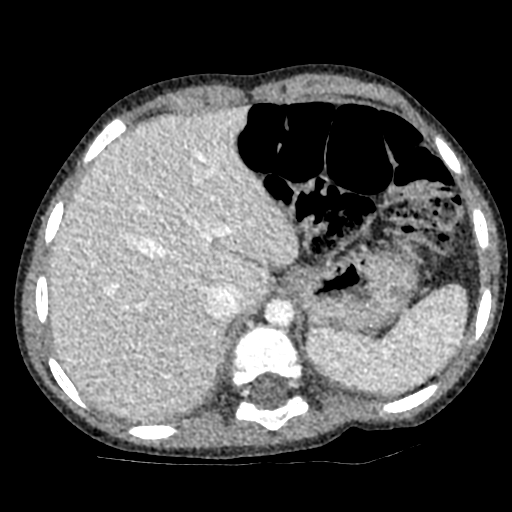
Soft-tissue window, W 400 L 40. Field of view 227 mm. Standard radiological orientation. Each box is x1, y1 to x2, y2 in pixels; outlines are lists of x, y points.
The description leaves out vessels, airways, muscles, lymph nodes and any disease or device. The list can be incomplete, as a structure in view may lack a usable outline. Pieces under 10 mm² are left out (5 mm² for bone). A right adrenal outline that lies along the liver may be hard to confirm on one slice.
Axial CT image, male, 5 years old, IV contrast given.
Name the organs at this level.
Spinal canal, esophagus, liver, spleen, stomach and large intestine.
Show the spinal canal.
At x1=247 y1=373 x2=291 y2=409.
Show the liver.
Outline [238, 105, 245, 106, 246, 114, 234, 134, 233, 150, 293, 232, 297, 247, 295, 259, 289, 264, 272, 264, 260, 296, 228, 325, 217, 377, 197, 409, 157, 423, 135, 422, 106, 413, 87, 401, 75, 387, 60, 363, 52, 339, 47, 263, 68, 201, 100, 153, 134, 125, 155, 116, 184, 116].
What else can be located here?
Esophagus: x1=281 y1=267 x2=303 y2=293
Spleen: outline [447, 283, 459, 284, 467, 295, 463, 335, 447, 362, 422, 383, 393, 394, 367, 393, 328, 379, 309, 359, 306, 339, 312, 329, 340, 327, 368, 336, 384, 336, 405, 312]
Stomach: outline [363, 251, 392, 252, 415, 263, 417, 287, 405, 309, 389, 326, 376, 333, 339, 325, 311, 325, 298, 303, 298, 294, 304, 289, 302, 268, 324, 267, 344, 256]
Large intestine: outline [292, 98, 353, 98, 391, 108, 408, 117, 426, 137, 459, 186, 465, 217, 455, 252, 447, 256, 405, 239, 388, 221, 379, 218, 335, 256, 324, 261, 312, 259, 287, 217, 254, 177, 234, 144, 253, 102]
Skeleton: x1=35 y1=277 x2=48 y2=321; x1=45 y1=202 x2=63 y2=242; outline [51, 358, 60, 366, 74, 386, 79, 398, 85, 406, 84, 407, 76, 403, 59, 385, 49, 365, 49, 361]; outline [116, 119, 124, 125, 125, 129, 107, 144, 96, 156, 88, 161, 85, 161, 84, 159, 86, 154, 95, 139, 106, 126]; x1=129 y1=425 x2=175 y2=439; outline [261, 327, 279, 330, 285, 335, 295, 352, 296, 358, 293, 364, 300, 367, 299, 375, 296, 377, 285, 376, 267, 370, 259, 373, 249, 381, 237, 384, 234, 381, 234, 374, 245, 371, 243, 368, 239, 368, 235, 362, 237, 346, 240, 340, 248, 333]; outline [295, 397, 299, 397, 307, 404, 306, 411, 302, 414, 290, 417, 277, 429, 268, 429, 259, 422, 239, 419, 236, 416, 236, 412, 243, 402, 252, 404, 258, 410, 275, 410, 283, 407]; outline [432, 385, 436, 386, 434, 392, 427, 399, 415, 407, 400, 412, 388, 412, 383, 408, 386, 404, 400, 400]; x1=436 y1=138 x2=460 y2=172; x1=473 y1=209 x2=488 y2=248; x1=475 y1=290 x2=491 y2=339
Outer skin contour: outline [303, 64, 351, 66, 393, 82, 445, 128, 483, 179, 510, 240, 507, 282, 510, 288, 483, 360, 462, 390, 427, 420, 396, 429, 350, 431, 304, 451, 237, 459, 190, 459, 136, 454, 98, 441, 70, 422, 45, 396, 23, 359, 16, 334, 14, 296, 20, 257, 30, 225, 48, 187, 94, 122, 113, 104, 136, 90, 187, 75, 253, 74]